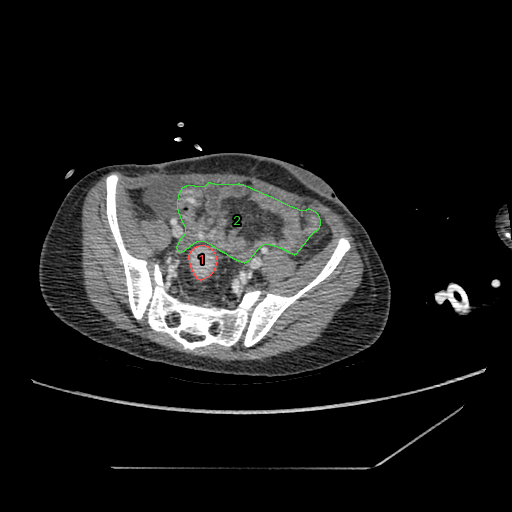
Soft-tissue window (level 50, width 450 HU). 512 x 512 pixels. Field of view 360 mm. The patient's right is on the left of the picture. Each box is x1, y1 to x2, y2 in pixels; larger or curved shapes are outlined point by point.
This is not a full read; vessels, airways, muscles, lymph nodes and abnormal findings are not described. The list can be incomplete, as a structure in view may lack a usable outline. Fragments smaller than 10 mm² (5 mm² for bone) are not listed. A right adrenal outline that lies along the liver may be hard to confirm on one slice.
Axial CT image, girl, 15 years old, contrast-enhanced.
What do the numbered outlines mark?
1: large intestine
2: small intestine
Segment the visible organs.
[{"structure": "small intestine", "location": ["outline [208, 182, 243, 184, 300, 210, 309, 208, 318, 214, 319, 228, 294, 255, 264, 244, 244, 263, 204, 241, 197, 241, 179, 252, 176, 246, 185, 233, 185, 227, 177, 209, 178, 194, 186, 185, 204, 186]"]},
{"structure": "large intestine", "location": ["x1=188 y1=245 x2=217 y2=280"]},
{"structure": "bones", "location": ["outline [112, 175, 117, 177, 115, 212, 123, 246, 132, 257, 146, 262, 153, 292, 157, 285, 153, 274, 156, 264, 164, 291, 182, 304, 233, 311, 248, 292, 260, 293, 247, 310, 247, 320, 234, 343, 228, 347, 212, 342, 193, 349, 185, 348, 167, 332, 157, 331, 150, 325, 148, 313, 151, 297, 142, 316, 139, 319, 134, 316, 127, 293, 124, 265, 106, 212, 106, 180] with a hole [175, 311, 180, 313, 181, 323, 176, 328, 169, 328, 163, 317] with a hole [214, 320, 218, 323, 219, 332, 215, 337, 207, 331] with a hole [194, 328, 198, 334, 206, 337, 203, 341, 190, 343, 178, 334, 182, 329, 191, 331]", "outline [341, 238, 348, 241, 349, 248, 332, 272, 291, 303, 278, 316, 271, 327, 259, 340, 252, 345, 246, 346, 244, 344, 245, 336, 250, 324, 251, 315, 256, 306, 269, 293, 282, 297, 291, 297, 312, 282, 329, 261]"]},
{"structure": "skin surface", "location": ["outline [219, 153, 251, 154, 298, 162, 327, 181, 361, 224, 381, 258, 389, 283, 387, 319, 378, 337, 367, 348, 332, 365, 295, 375, 254, 377, 210, 373, 140, 359, 103, 345, 69, 326, 51, 310, 40, 287, 40, 255, 60, 205, 78, 180, 107, 166, 159, 164, 197, 154]", "x1=497 y1=214 x2=510 y2=240"]}]